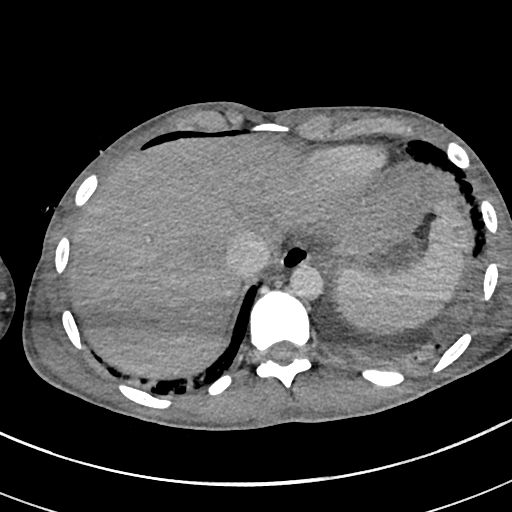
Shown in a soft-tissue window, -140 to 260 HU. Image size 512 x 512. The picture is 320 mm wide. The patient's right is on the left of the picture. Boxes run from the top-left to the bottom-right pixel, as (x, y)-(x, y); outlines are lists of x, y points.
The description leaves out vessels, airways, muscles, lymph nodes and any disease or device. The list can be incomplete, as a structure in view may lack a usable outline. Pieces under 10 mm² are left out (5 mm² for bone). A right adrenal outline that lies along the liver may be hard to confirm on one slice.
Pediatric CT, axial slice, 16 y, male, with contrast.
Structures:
- Liver: outline (253, 134) (267, 136) (310, 154) (302, 181) (315, 196) (355, 190) (402, 162) (415, 161) (451, 176) (465, 205) (450, 198) (441, 199) (424, 213) (412, 231) (374, 249) (359, 252) (338, 248) (321, 231) (299, 227) (286, 229) (277, 238) (262, 266) (243, 279) (223, 339) (212, 357) (197, 371) (179, 377) (148, 377) (107, 361) (86, 338) (70, 291) (72, 245) (76, 226) (86, 208) (118, 166) (140, 150) (173, 141)
- Right lung: outline (252, 287) (255, 288) (255, 294) (249, 308) (249, 315) (247, 318) (245, 333) (237, 348) (237, 351) (230, 364) (222, 369) (218, 375) (213, 373) (211, 374) (209, 373) (210, 367) (218, 360) (230, 345) (240, 309) (242, 307) (246, 294)
- Spinal canal: outline (283, 342) (289, 342) (295, 348) (295, 355) (293, 359) (286, 364) (276, 362) (273, 360) (271, 356) (272, 349) (277, 344)
- Esophagus: outline (296, 241) (306, 243) (309, 249) (310, 256) (304, 263) (295, 269) (288, 272) (284, 272) (279, 268) (278, 265) (279, 254) (286, 246)
- Heart: outline (344, 144) (362, 144) (386, 151) (389, 156) (386, 169) (372, 180) (352, 189) (330, 191) (323, 194) (312, 193) (304, 183) (304, 174) (309, 159) (321, 150)
- Spleen: outline (443, 200) (450, 200) (464, 217) (469, 240) (469, 252) (463, 254) (461, 275) (448, 300) (429, 320) (400, 333) (370, 333) (351, 323) (341, 314) (337, 304) (340, 273) (350, 269) (372, 276) (387, 276) (415, 266) (427, 251) (430, 226) (436, 219) (436, 207)
- Stomach: outline (408, 235) (412, 235) (416, 238) (421, 249) (419, 259) (411, 266) (387, 274) (365, 273) (352, 268) (352, 260) (358, 254) (372, 252)
- Left lung: outline (415, 140) (427, 142) (445, 153) (447, 158) (460, 170) (463, 175) (463, 179) (471, 186) (471, 195) (473, 197) (472, 203) (470, 203) (461, 192) (460, 185) (456, 180) (456, 177) (451, 172) (435, 166) (431, 163) (419, 161) (408, 152) (408, 144); (471, 207)-(482, 229); (476, 241)-(480, 250)
- Bones: outline (63, 238) (65, 238) (68, 241) (69, 251) (67, 262) (64, 268) (59, 272) (56, 268) (55, 252) (58, 244); outline (66, 311) (68, 311) (71, 314) (76, 325) (81, 346) (79, 348) (75, 346) (71, 341) (63, 325) (62, 316); outline (92, 175) (95, 176) (97, 185) (87, 200) (81, 205) (78, 205) (75, 200) (76, 193) (81, 184); outline (121, 385) (140, 390) (158, 399) (168, 400) (170, 403) (164, 408) (155, 408) (140, 404) (125, 396) (119, 388); outline (225, 375) (230, 377) (230, 383) (221, 392) (212, 395) (209, 392) (210, 386); outline (263, 290) (287, 293) (303, 306) (307, 314) (309, 335) (302, 345) (282, 339) (264, 350) (259, 350) (253, 344) (251, 313) (257, 301) (267, 293); (254, 124)-(287, 131); outline (296, 358) (306, 359) (310, 363) (310, 366) (306, 370) (299, 371) (296, 373) (288, 387) (279, 378) (275, 376) (261, 377) (258, 375) (256, 371) (262, 363) (265, 363) (269, 360) (281, 366) (287, 366); outline (366, 370) (394, 371) (400, 374) (403, 377) (403, 379) (399, 383) (391, 386) (380, 386) (364, 377) (363, 372); outline (465, 334) (468, 334) (470, 336) (470, 341) (466, 348) (452, 362) (440, 370) (434, 371) (434, 368) (444, 353); outline (451, 143) (458, 145) (465, 152) (468, 158) (468, 165) (466, 167) (458, 166) (449, 158) (448, 147); outline (484, 201) (487, 201) (492, 206) (496, 215) (497, 225) (494, 232) (492, 232) (487, 227) (483, 218) (481, 206); outline (491, 264) (496, 265) (497, 279) (491, 295) (489, 298) (486, 299) (484, 296) (483, 282) (486, 270)
- Skin surface: outline (216, 101) (234, 102) (265, 111) (315, 106) (399, 108) (427, 116) (458, 136) (482, 162) (510, 208) (510, 353) (414, 401) (374, 415) (227, 432) (154, 425) (92, 405) (45, 381) (26, 357) (19, 327) (14, 324) (1, 335) (1, 262) (17, 289) (23, 292) (40, 257) (53, 209) (106, 146) (164, 112) (188, 104)